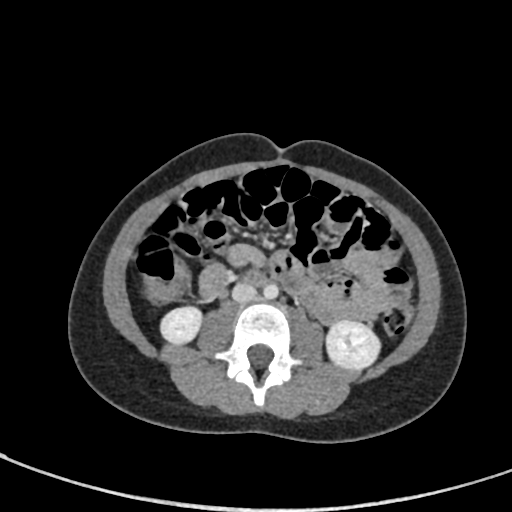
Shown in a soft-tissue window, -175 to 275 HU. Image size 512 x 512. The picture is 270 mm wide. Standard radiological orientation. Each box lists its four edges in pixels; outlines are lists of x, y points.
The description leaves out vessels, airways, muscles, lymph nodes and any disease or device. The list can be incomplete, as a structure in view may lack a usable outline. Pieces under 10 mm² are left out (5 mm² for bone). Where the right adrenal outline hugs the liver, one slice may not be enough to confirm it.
Pediatric CT, axial slice, 4-year-old girl, with contrast.
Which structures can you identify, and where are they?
| Label | Position |
|---|---|
| Large intestine | outline (150, 234) (167, 240) (189, 268) (192, 284) (187, 297) (181, 302) (165, 307) (152, 307) (144, 301) (142, 280) (134, 263) (134, 253) (141, 240); left=383, top=300, right=417, bottom=336 |
| Small intestine | outline (273, 164) (301, 168) (375, 205) (389, 219) (401, 239) (403, 253) (399, 264) (410, 276) (411, 295) (389, 304) (371, 324) (342, 318) (325, 325) (312, 317) (300, 300) (277, 282) (262, 288) (244, 282) (241, 275) (252, 265) (233, 266) (214, 252) (205, 236) (198, 233) (197, 240) (203, 252) (215, 258) (226, 270) (224, 289) (210, 299) (202, 299) (198, 294) (198, 281) (203, 263) (194, 257) (181, 255) (167, 238) (151, 229) (153, 221) (174, 198) (190, 188) with a hole (220, 212) (243, 228) (254, 226) (261, 218) (265, 218) (272, 228) (284, 227) (291, 213) (297, 229) (295, 241) (291, 246) (276, 247) (269, 256) (250, 244) (231, 244) (228, 228) (217, 218) with a hole (319, 223) (324, 223) (329, 232) (339, 234) (340, 240) (323, 245) (314, 230) with a hole (332, 267) (346, 268) (359, 280) (345, 276) (326, 281) (321, 272) |
| Right kidney | left=160, top=305, right=202, bottom=345 |
| Left kidney | left=326, top=320, right=380, bottom=369 |
| Skeleton | outline (258, 304) (272, 306) (284, 315) (289, 330) (288, 353) (293, 360) (299, 361) (290, 366) (290, 376) (287, 380) (266, 389) (262, 405) (254, 402) (254, 395) (246, 384) (236, 381) (234, 376) (229, 377) (227, 373) (229, 362) (216, 357) (219, 353) (227, 352) (232, 346) (234, 330) (240, 314) (250, 306) with a hole (255, 343) (267, 344) (274, 352) (274, 358) (269, 365) (270, 374) (261, 388) (254, 386) (247, 371) (249, 362) (246, 351) |
| Outer skin contour | outline (234, 133) (257, 134) (281, 144) (319, 140) (339, 146) (392, 175) (418, 199) (437, 223) (453, 253) (463, 283) (465, 342) (449, 387) (418, 418) (378, 436) (339, 443) (313, 443) (259, 433) (195, 433) (155, 425) (123, 412) (102, 398) (80, 373) (69, 345) (68, 308) (78, 269) (96, 232) (115, 206) (157, 168) (197, 144) |